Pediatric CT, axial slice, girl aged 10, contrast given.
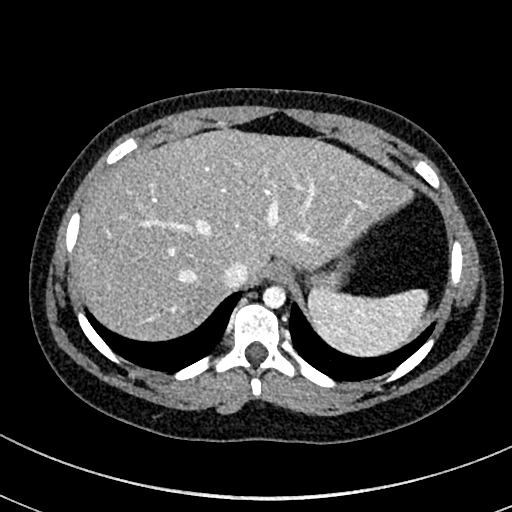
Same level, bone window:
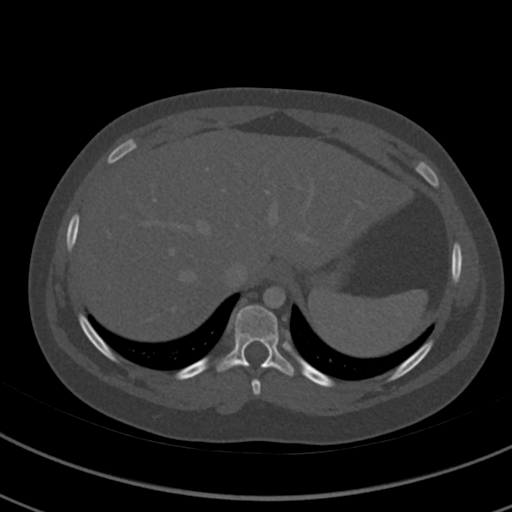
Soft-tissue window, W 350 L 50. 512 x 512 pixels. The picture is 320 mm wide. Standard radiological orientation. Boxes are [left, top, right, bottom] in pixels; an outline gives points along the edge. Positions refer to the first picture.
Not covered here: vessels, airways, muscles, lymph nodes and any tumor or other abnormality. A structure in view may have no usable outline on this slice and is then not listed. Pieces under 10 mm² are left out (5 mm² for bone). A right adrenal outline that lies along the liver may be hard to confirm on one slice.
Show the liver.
Outline 218,129 323,141 403,182 414,190 415,195 317,269 302,272 285,257 271,256 250,281 227,291 202,321 187,333 157,341 122,336 89,312 76,287 73,263 86,193 104,172 132,156; outline 431,306 435,307 432,316 425,325 414,336 410,338 419,325 425,312; 178.7 cm².
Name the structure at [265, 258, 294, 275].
Esophagus.
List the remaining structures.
Spinal canal: [244, 341, 267, 365]
Right lung: outline 233,294 238,294 238,299 217,342 201,358 178,369 153,369 127,359 102,338 90,319 93,317 106,330 128,340 169,342 187,336 199,328; 14.1 cm²
Left lung: outline 294,305 322,342 336,352 352,358 387,356 411,344 428,329 429,334 408,357 394,367 364,379 339,379 317,369 296,348 290,332 290,317; 12.5 cm²
Spleen: outline 314,286 362,297 389,296 415,289 424,289 428,294 419,321 399,346 382,355 355,356 332,346 315,327 307,306 308,293; 24.1 cm²
Stomach: outline 350,250 352,250 355,255 355,262 352,274 345,286 340,289 332,289 318,284 313,284 309,288 306,288 304,286 303,277 305,275 309,275 321,270; 4.5 cm²
Bones: [66, 214, 79, 251]; outline 80,314 87,320 94,331 108,347 117,360 116,361 110,359 103,354 90,341 80,325; outline 129,139 132,139 136,146 119,159 112,163 109,163 107,161 107,158 110,153 120,144; outline 204,358 207,358 207,367 203,371 193,377 186,379 178,379 176,377 177,373 181,370; outline 249,305 261,306 275,316 278,333 276,348 293,367 294,371 291,376 274,367 262,368 260,366 268,356 268,349 257,340 250,342 244,349 244,356 249,364 248,366 236,365 223,371 217,370 216,366 218,363 234,348 236,314 243,307; [251, 379, 260, 394]; outline 286,341 291,347 292,351 297,356 329,378 332,381 333,385 329,387 321,386 303,375 301,372 301,365 299,362 291,352 282,346 282,344; outline 429,341 432,342 431,347 424,357 416,365 403,375 395,379 389,380 389,378 402,363; outline 420,162 424,162 434,172 438,180 437,186 432,185 416,170 416,166; [451, 242, 462, 282]
Skin surface: outline 219,88 308,90 365,100 396,112 419,126 453,161 495,236 503,272 503,301 497,331 487,356 471,380 443,407 399,429 343,443 189,441 156,435 106,415 79,398 55,373 40,347 32,324 28,277 38,226 58,183 89,142 122,115 172,96